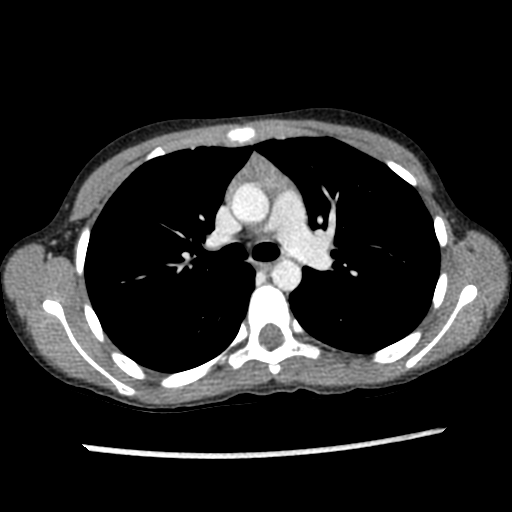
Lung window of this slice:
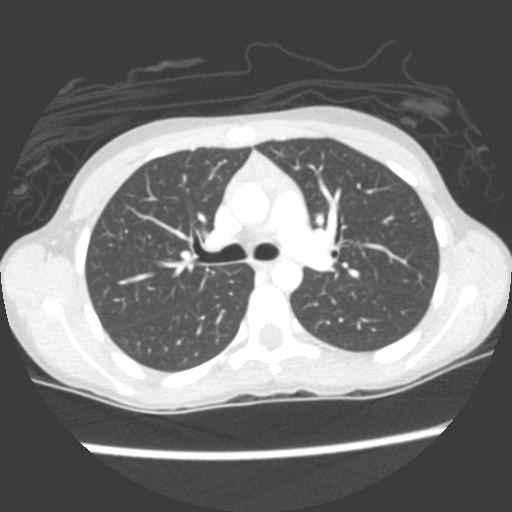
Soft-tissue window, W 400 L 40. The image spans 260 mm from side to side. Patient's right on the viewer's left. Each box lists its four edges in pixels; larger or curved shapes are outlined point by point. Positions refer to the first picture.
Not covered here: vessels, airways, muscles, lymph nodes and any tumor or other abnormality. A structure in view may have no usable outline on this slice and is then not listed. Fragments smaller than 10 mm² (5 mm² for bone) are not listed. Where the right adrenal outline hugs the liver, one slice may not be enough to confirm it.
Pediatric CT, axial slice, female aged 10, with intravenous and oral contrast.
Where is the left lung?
Outline (326, 137) (377, 160) (410, 185) (431, 218) (439, 248) (439, 271) (427, 311) (407, 334) (375, 351) (348, 351) (318, 339) (300, 324) (290, 306) (290, 295) (302, 281) (304, 267) (319, 272) (334, 269) (332, 251) (338, 248) (334, 237) (340, 192) (332, 196) (320, 184) (329, 210) (325, 219) (320, 213) (315, 217) (316, 226) (313, 227) (298, 186) (256, 147) (267, 140); 60.1 cm².
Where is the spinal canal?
At left=259, top=324, right=282, bottom=348.
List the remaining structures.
Right lung: outline (268, 140) (275, 143) (275, 159) (271, 160) (255, 149) (251, 151) (229, 180) (215, 212) (213, 228) (203, 234) (201, 242) (208, 252) (239, 244) (247, 255) (243, 261) (253, 269) (253, 289) (235, 336) (214, 357) (188, 369) (160, 371) (139, 363) (104, 330) (86, 285) (84, 267) (90, 235) (104, 207) (123, 182) (149, 160) (180, 150) (244, 148) with a hole (159, 221) (178, 229) (186, 238) (180, 238) (161, 226) with a hole (184, 250) (197, 256) (194, 266) (176, 274) (173, 268) (164, 264) (180, 261); 70.6 cm²
Thymus: outline (254, 153) (261, 155) (276, 167) (284, 174) (286, 178) (285, 180) (282, 182) (275, 182) (261, 178) (253, 178) (244, 180) (237, 185) (233, 185) (232, 180); 2.4 cm²
Esophagus: left=255, top=262, right=271, bottom=274
Bones: outline (45, 300) (53, 300) (61, 306) (67, 325) (79, 346) (94, 362) (110, 376) (131, 388) (133, 390) (131, 394) (120, 392) (115, 384) (108, 377) (95, 368) (84, 358) (71, 342) (64, 325) (60, 320) (56, 316) (47, 312) (44, 309) (43, 303); left=76, top=231, right=89, bottom=271; left=85, top=306, right=102, bottom=339; outline (114, 354) (120, 354) (133, 361) (141, 371) (142, 377) (137, 378) (126, 373) (115, 362) (113, 358); left=149, top=148, right=163, bottom=157; outline (211, 360) (215, 360) (208, 367) (204, 374) (196, 380) (176, 387) (167, 387) (164, 384) (164, 381) (170, 376) (179, 372) (184, 372) (196, 368); left=229, top=128, right=253, bottom=140; outline (268, 285) (278, 289) (283, 296) (289, 315) (288, 327) (292, 337) (299, 344) (305, 344) (316, 349) (318, 354) (315, 357) (300, 354) (288, 356) (278, 362) (279, 370) (275, 373) (270, 370) (270, 365) (267, 362) (258, 359) (248, 359) (240, 366) (234, 367) (229, 362) (230, 357) (244, 349) (248, 344) (250, 334) (248, 315) (252, 296) (259, 287) with a hole (269, 322) (277, 325) (285, 337) (285, 342) (271, 352) (265, 350) (257, 339) (260, 329); left=234, top=325, right=247, bottom=342; outline (415, 333) (417, 333) (419, 337) (415, 344) (404, 355) (394, 361) (384, 363) (376, 360) (376, 357) (381, 350); left=388, top=162, right=415, bottom=183; outline (469, 285) (475, 287) (475, 297) (458, 310) (448, 328) (439, 339) (412, 366) (407, 366) (406, 363) (408, 360) (425, 348) (440, 333) (454, 312) (462, 290); left=434, top=218, right=447, bottom=244; left=434, top=275, right=446, bottom=306
Skin surface: outline (317, 107) (364, 114) (405, 134) (428, 157) (457, 206) (510, 249) (510, 299) (480, 342) (449, 363) (390, 387) (362, 389) (336, 396) (301, 392) (249, 395) (205, 407) (156, 411) (135, 409) (60, 381) (36, 362) (17, 337) (1, 300) (1, 256) (51, 219) (79, 172) (96, 153) (132, 130) (164, 120) (255, 115)